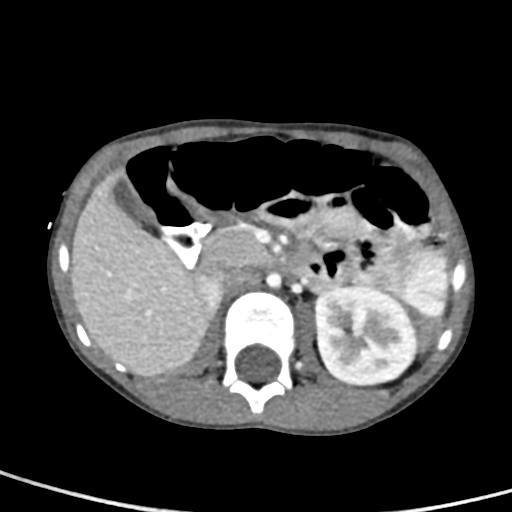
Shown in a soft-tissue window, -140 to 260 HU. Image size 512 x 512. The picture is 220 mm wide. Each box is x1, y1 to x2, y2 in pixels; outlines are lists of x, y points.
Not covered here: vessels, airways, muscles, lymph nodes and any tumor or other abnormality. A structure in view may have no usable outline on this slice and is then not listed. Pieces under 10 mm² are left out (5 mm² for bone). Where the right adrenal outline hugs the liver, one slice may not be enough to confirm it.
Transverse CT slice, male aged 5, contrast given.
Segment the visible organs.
Liver: outline [116, 169, 119, 173, 110, 191, 113, 205, 130, 224, 171, 252, 206, 316, 205, 334, 190, 359, 175, 369, 147, 376, 128, 369, 99, 346, 80, 315, 72, 285, 72, 246, 78, 220, 96, 188]
Gallbladder: outline [122, 174, 126, 178, 141, 206, 142, 217, 141, 220, 136, 223, 129, 220, 119, 210, 112, 198, 112, 190, 114, 185, 117, 179]
Large intestine: outline [264, 134, 274, 135, 282, 141, 309, 138, 320, 143, 352, 146, 371, 154, 374, 166, 361, 183, 350, 189, 319, 195, 290, 191, 284, 197, 270, 199, 256, 209, 226, 220, 206, 235, 193, 269, 187, 271, 171, 247, 153, 231, 146, 208, 124, 172, 126, 160, 152, 146, 189, 140, 234, 140]; x1=415 y1=317 x2=433 y2=353
Duodenum: outline [212, 232, 215, 234, 215, 236, 209, 246, 207, 259, 222, 272, 224, 285, 221, 301, 216, 315, 210, 322, 204, 304, 192, 282, 192, 276, 200, 263, 201, 253, 206, 239]; x1=291 y1=254 x2=324 y2=278
Pancreas: x1=209 y1=230 x2=274 y2=266
Spinal canal: x1=237 y1=346 x2=279 y2=381
Small intestine: outline [379, 164, 398, 165, 410, 172, 428, 195, 447, 229, 450, 242, 448, 293, 446, 309, 440, 317, 425, 315, 389, 291, 377, 287, 344, 285, 313, 294, 306, 285, 326, 276, 322, 258, 300, 248, 290, 231, 256, 216, 256, 212, 269, 201, 283, 199, 293, 192, 313, 198, 353, 190, 364, 183]
Left kidney: outline [346, 287, 382, 292, 398, 302, 407, 315, 415, 334, 416, 351, 408, 366, 395, 378, 356, 385, 337, 379, 326, 367, 318, 347, 316, 302, 323, 292]
Bones: x1=59 y1=246 x2=68 y2=270; x1=77 y1=325 x2=90 y2=345; x1=117 y1=364 x2=124 y2=370; outline [253, 292, 271, 294, 281, 300, 289, 309, 293, 321, 293, 347, 287, 359, 291, 386, 285, 386, 282, 394, 267, 399, 258, 413, 252, 411, 244, 396, 230, 391, 230, 386, 223, 382, 227, 371, 225, 340, 228, 311, 240, 297] with a hole [255, 342, 269, 346, 282, 360, 278, 380, 259, 391, 238, 380, 233, 365, 239, 350]; x1=438 y1=330 x2=451 y2=349; x1=452 y1=265 x2=464 y2=289
Skin surface: outline [207, 119, 261, 125, 344, 124, 369, 128, 410, 141, 431, 161, 467, 233, 476, 274, 476, 298, 469, 332, 459, 354, 440, 379, 410, 405, 369, 427, 340, 435, 307, 436, 262, 429, 189, 427, 138, 407, 96, 376, 73, 351, 56, 318, 47, 277, 50, 229, 68, 185, 97, 150, 118, 138, 168, 124]